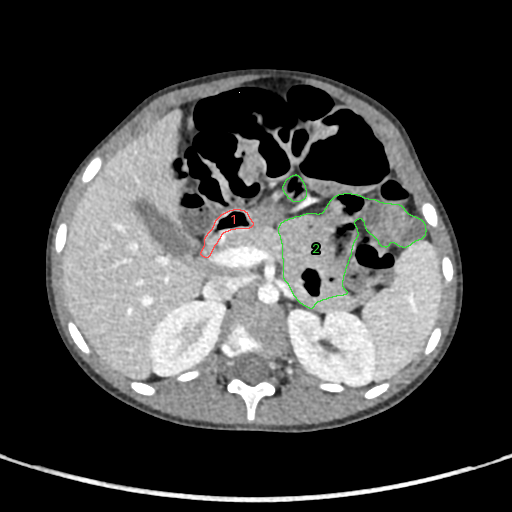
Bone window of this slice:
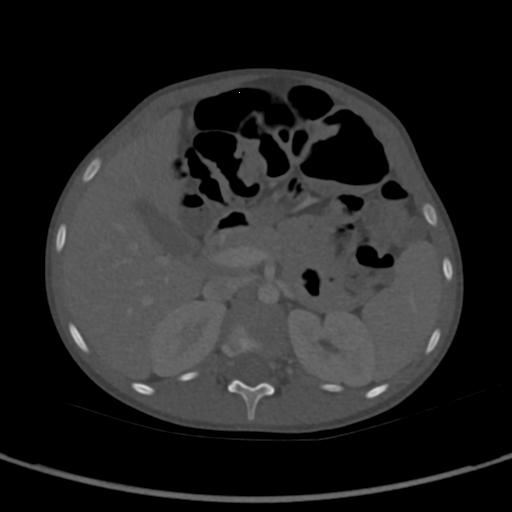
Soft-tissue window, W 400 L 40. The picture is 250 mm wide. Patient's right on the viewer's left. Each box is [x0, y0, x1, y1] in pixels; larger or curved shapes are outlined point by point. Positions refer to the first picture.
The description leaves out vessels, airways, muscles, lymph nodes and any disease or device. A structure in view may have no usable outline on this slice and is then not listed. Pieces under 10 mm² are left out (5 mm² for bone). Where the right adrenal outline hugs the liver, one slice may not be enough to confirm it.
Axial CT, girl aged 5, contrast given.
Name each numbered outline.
1: duodenum
2: small bowel
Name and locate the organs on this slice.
The liver is at outline 176,109 180,110 176,149 168,163 170,176 180,184 175,214 140,194 131,198 130,207 144,233 161,252 181,262 202,262 208,267 208,272 195,297 176,306 157,322 148,345 149,372 141,379 132,379 98,354 73,318 65,281 68,235 76,208 98,174 127,145. Gallbladder: outline 136,196 148,199 173,219 189,239 191,250 187,255 178,258 174,257 162,250 152,240 136,217 132,208 132,200. Right kidney: outline 193,301 217,302 225,307 217,338 208,353 192,366 171,375 158,375 153,371 150,359 154,333 165,316. Large bowel at outline 296,83 325,89 337,102 355,110 370,124 387,150 391,174 408,189 409,199 388,202 374,189 366,193 342,191 322,195 312,190 293,170 283,179 267,181 255,202 220,212 205,232 191,234 185,231 177,222 182,184 172,176 170,165 192,137 191,111 194,103 202,96 241,85 282,92; [344, 235, 396, 292]. The duodenum is at outline 233,209 240,209 247,212 253,222 253,225 249,228 236,228 224,232 214,246 210,255 208,257 202,256 200,252 204,245 204,238 212,228 215,220 221,214. Pancreas: [223, 227, 280, 250]; outline 368,290 371,291 368,296 362,302 352,307 333,311 321,311 316,308 317,304 325,300 342,296 357,296. Vertebral canal: [235, 353, 268, 384]. Stomach: [250, 202, 285, 224]. Small bowel: outline 343,193 401,205 424,222 425,235 406,247 393,242 385,247 366,230 364,222 357,219 354,223 358,235 342,281 347,293 323,299 309,308 296,299 283,278 278,227 284,220 295,216 321,213 334,196; [282, 174, 306, 201]. Left kidney at outline 297,309 316,315 321,325 326,316 333,312 351,314 364,324 374,346 374,370 369,382 351,386 328,381 311,373 300,363 290,341 287,323 289,314. Spleen: outline 419,241 426,241 432,246 438,261 440,297 435,320 417,353 400,370 377,381 374,378 376,345 362,316 362,309 392,283 400,256. The bone is at [55, 224, 66, 251]; [68, 323, 89, 352]; [82, 158, 101, 182]; [131, 382, 154, 395]; [178, 371, 198, 381]; outline 239,326 243,328 247,337 252,339 258,346 252,347 244,351 240,351 230,356 223,350 222,347 225,344 233,352 236,352 240,348 240,346 237,345 231,339 233,333; outline 234,379 238,379 251,387 256,386 262,382 267,382 274,388 274,392 271,395 264,395 258,400 255,406 253,419 248,419 248,408 242,396 239,393 230,392 227,388 228,385; [320, 383, 342, 391]; [365, 383, 388, 398]; [422, 203, 437, 226]; [425, 328, 440, 353]; [442, 257, 453, 281]. Body surface (skin): outline 243,70 284,70 330,80 353,88 386,108 406,132 455,234 461,260 461,308 445,353 423,382 401,401 348,425 303,432 228,431 160,419 121,401 89,377 69,352 52,316 46,289 48,232 60,196 80,163 136,106 159,90 203,76.